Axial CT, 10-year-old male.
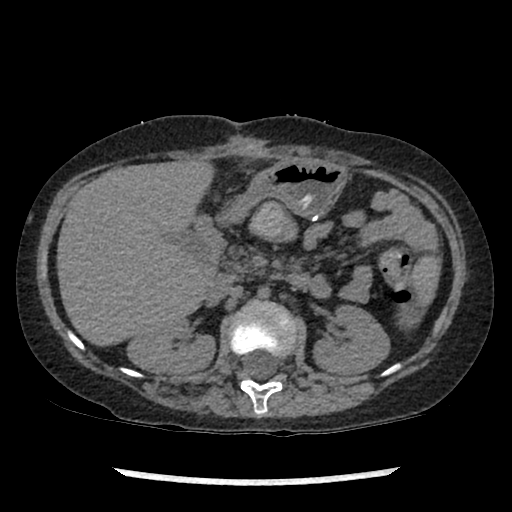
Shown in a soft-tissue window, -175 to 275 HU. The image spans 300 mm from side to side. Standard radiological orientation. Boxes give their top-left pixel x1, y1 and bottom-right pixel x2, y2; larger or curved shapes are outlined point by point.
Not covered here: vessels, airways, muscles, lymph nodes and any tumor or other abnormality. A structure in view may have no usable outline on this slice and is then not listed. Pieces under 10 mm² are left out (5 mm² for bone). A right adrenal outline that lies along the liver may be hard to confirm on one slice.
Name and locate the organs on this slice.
Liver: outline [192, 160, 207, 162, 213, 168, 212, 179, 191, 222, 186, 226, 164, 225, 156, 230, 155, 236, 162, 244, 202, 267, 204, 293, 200, 305, 190, 313, 158, 321, 115, 343, 91, 343, 73, 325, 58, 278, 58, 243, 69, 208, 87, 185, 108, 172, 130, 166]. Right kidney at outline [175, 318, 185, 318, 188, 321, 188, 330, 184, 335, 173, 339, 170, 343, 171, 347, 180, 348, 202, 336, 211, 336, 215, 341, 215, 351, 209, 363, 204, 368, 190, 373, 157, 373, 137, 366, 127, 352, 128, 344, 133, 337, 155, 324]. Gallbladder: x1=157 y1=226 x2=214 y2=263. Duodenum: outline [200, 214, 209, 215, 215, 228, 226, 240, 225, 247, 217, 265, 217, 271, 221, 274, 233, 273, 235, 275, 235, 278, 226, 294, 219, 302, 211, 307, 207, 307, 205, 305, 206, 290, 203, 269, 215, 259, 216, 246, 208, 237, 194, 228, 194, 219]; x1=285 y1=272 x2=310 y2=291. Stomach at outline [289, 159, 320, 160, 344, 169, 345, 185, 325, 215, 305, 218, 278, 198, 266, 196, 251, 207, 243, 221, 224, 228, 216, 223, 217, 212, 229, 198, 243, 192, 250, 181, 266, 168]. Pancreas at x1=219 y1=244 x2=263 y2=281. Spinal canal at x1=243 y1=352 x2=276 y2=379. The large intestine is at x1=248 y1=200 x2=298 y2=243; x1=377 y1=246 x2=413 y2=304. Small intestine at x1=303 y1=221 x2=333 y2=250; x1=310 y1=274 x2=331 y2=297; x1=337 y1=264 x2=372 y2=303; outline [391, 187, 403, 192, 408, 200, 421, 209, 423, 215, 434, 225, 438, 236, 438, 253, 414, 252, 403, 241, 391, 238, 361, 247, 356, 240, 358, 229, 342, 224, 341, 215, 350, 210, 362, 209, 367, 221, 374, 221, 391, 214, 390, 210, 370, 208, 374, 191, 388, 192]. Left kidney at outline [343, 304, 358, 306, 371, 314, 389, 339, 390, 350, 386, 358, 374, 368, 363, 373, 349, 375, 332, 373, 319, 367, 312, 356, 312, 347, 319, 338, 325, 338, 335, 344, 344, 343, 347, 340, 346, 328, 336, 324, 334, 313, 335, 308]. Spleen: outline [428, 254, 436, 256, 439, 261, 438, 284, 420, 322, 411, 333, 406, 334, 395, 325, 394, 313, 410, 303, 413, 299, 414, 295, 411, 286, 412, 272, 416, 261, 421, 256]. The bones are at x1=69 y1=333 x2=83 y2=348; x1=122 y1=368 x2=140 y2=376; x1=232 y1=324 x2=276 y2=353; outline [248, 379, 260, 386, 272, 381, 279, 382, 282, 386, 279, 391, 275, 391, 268, 396, 265, 401, 266, 410, 263, 412, 258, 413, 255, 411, 254, 402, 251, 397, 240, 387, 242, 381]; x1=383 y1=365 x2=399 y2=374. Skin surface at outline [181, 114, 204, 114, 238, 121, 303, 116, 347, 130, 397, 138, 423, 150, 451, 174, 470, 201, 485, 234, 493, 271, 493, 310, 479, 353, 464, 376, 441, 401, 407, 419, 346, 431, 203, 433, 123, 421, 75, 394, 46, 370, 26, 341, 16, 299, 18, 247, 34, 200, 63, 164, 94, 142, 147, 120].